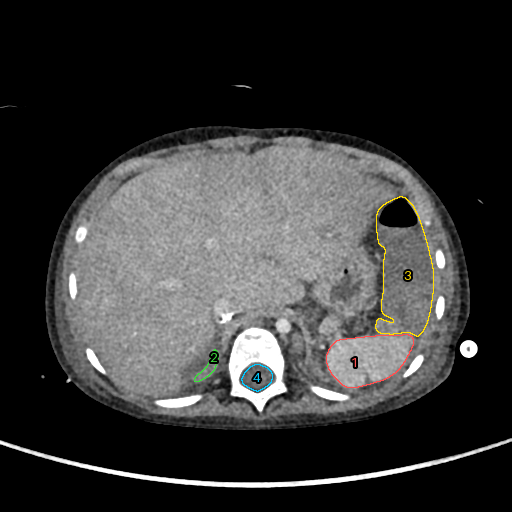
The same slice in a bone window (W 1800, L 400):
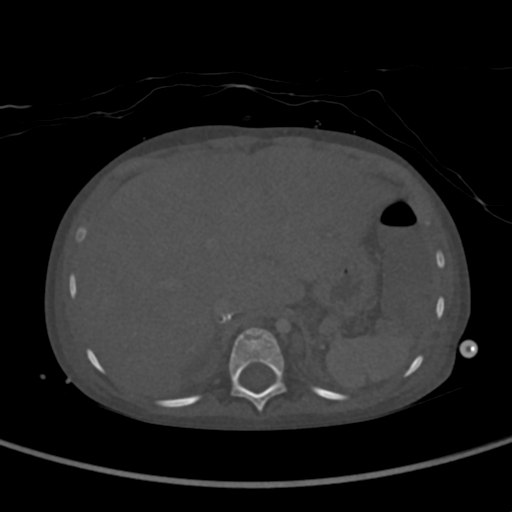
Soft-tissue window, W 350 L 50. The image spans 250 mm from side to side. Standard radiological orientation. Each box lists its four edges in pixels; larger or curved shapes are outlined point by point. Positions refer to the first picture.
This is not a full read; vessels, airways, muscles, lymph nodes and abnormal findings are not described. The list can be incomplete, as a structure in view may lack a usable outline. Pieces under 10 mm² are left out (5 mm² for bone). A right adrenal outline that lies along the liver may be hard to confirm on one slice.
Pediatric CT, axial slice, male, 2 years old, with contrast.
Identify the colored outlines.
1: spleen
2: right adrenal
3: large bowel
4: vertebral canal
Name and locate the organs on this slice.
The vertebral canal is at left=241, top=364, right=272, bottom=391. The liver is at outline (273, 146) (299, 148) (345, 163) (395, 194) (372, 209) (356, 246) (347, 249) (311, 284) (303, 282) (301, 299) (262, 311) (217, 297) (211, 309) (213, 337) (185, 371) (175, 394) (148, 395) (123, 387) (107, 372) (74, 315) (79, 289) (76, 259) (100, 210) (124, 183) (148, 170) (199, 156) (252, 154). Spleen at outline (402, 334) (412, 336) (411, 350) (400, 368) (383, 380) (358, 387) (346, 387) (328, 369) (326, 354) (336, 340). The stomach is at outline (356, 248) (365, 250) (373, 263) (376, 275) (375, 290) (369, 302) (359, 312) (349, 317) (342, 317) (319, 304) (313, 297) (311, 290) (317, 279) (330, 266) (348, 251). Pancreas: left=318, top=315, right=341, bottom=335. Large bowel at outline (399, 196) (405, 197) (413, 205) (419, 217) (433, 268) (430, 312) (418, 336) (409, 332) (380, 333) (375, 328) (378, 318) (393, 321) (381, 311) (385, 250) (377, 239) (376, 214) (383, 204). Right adrenal: left=194, top=349, right=218, bottom=381. The bone is at left=69, top=274, right=76, bottom=297; left=76, top=227, right=86, bottom=241; left=86, top=349, right=104, bottom=372; left=157, top=395, right=200, bottom=407; outline (250, 328) (257, 328) (270, 333) (277, 343) (283, 361) (281, 382) (285, 390) (270, 396) (261, 410) (248, 398) (232, 394) (233, 384) (229, 368) (232, 349) (237, 337) with a hole (252, 361) (260, 361) (266, 364) (277, 377) (273, 384) (259, 393) (250, 391) (238, 382) (240, 372); left=312, top=387, right=347, bottom=400; left=404, top=355, right=423, bottom=376; left=435, top=251, right=444, bottom=267; left=435, top=296, right=444, bottom=318. The body surface (skin) is at outline (198, 126) (315, 128) (351, 134) (390, 150) (418, 172) (453, 221) (469, 281) (469, 312) (465, 326) (457, 341) (452, 367) (436, 387) (400, 409) (362, 421) (293, 429) (204, 429) (152, 423) (119, 413) (89, 397) (68, 378) (48, 336) (45, 306) (50, 253) (66, 211) (80, 191) (121, 154) (151, 138).